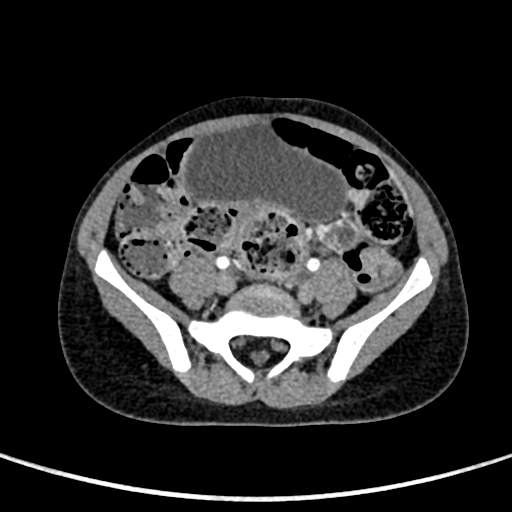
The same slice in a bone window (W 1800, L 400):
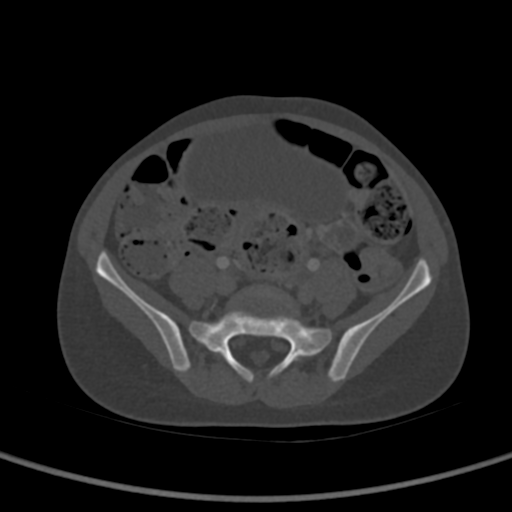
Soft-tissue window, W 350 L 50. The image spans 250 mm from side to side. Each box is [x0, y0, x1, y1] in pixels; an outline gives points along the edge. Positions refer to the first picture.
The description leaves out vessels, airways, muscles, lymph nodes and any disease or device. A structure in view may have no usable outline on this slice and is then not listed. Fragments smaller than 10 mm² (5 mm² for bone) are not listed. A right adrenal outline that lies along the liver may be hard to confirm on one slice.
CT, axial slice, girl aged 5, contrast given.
Anatomy:
| Structure | Location |
|---|---|
| Small intestine | outline 180,137 192,137 193,140 183,159 180,169 180,177 177,178 173,174 161,148 167,142; outline 338,219 345,219 353,223 361,232 361,236 351,246 344,248 339,253 325,254 319,252 315,248 319,234 329,223; 4.6 cm² |
| Large intestine | outline 152,152 164,157 192,209 200,205 234,206 242,213 231,247 211,253 191,247 192,255 162,276 143,278 132,273 120,261 114,226 118,196 126,178 138,161; outline 275,117 293,118 347,138 356,147 378,155 395,174 411,208 413,227 407,236 388,249 402,266 401,274 391,284 373,292 359,287 340,257 344,250 352,248 361,239 370,239 356,221 348,183 335,166 282,140 270,124; 44.4 cm² |
| Urinary bladder | outline 249,122 262,122 284,144 339,172 347,189 343,208 330,219 311,222 265,203 218,204 191,197 184,187 183,166 192,145 205,134; 25.9 cm² |
| Rectum | outline 256,209 278,210 301,223 307,254 294,276 264,280 253,278 243,270 236,239 242,220; 10.1 cm² |
| Bones | outline 102,251 107,254 120,277 137,295 148,304 168,315 175,322 190,363 190,366 185,371 176,370 173,367 162,337 149,317 120,289 95,271 98,256; outline 233,311 241,311 259,318 278,316 292,318 308,328 328,329 331,338 317,353 300,356 278,373 269,376 271,370 287,355 290,343 282,337 273,335 232,336 228,340 229,349 232,356 253,374 253,379 248,381 220,353 210,350 189,330 190,324 194,321 215,323; outline 421,258 425,260 429,268 432,278 430,283 390,312 367,336 353,359 345,377 337,381 332,381 328,376 328,371 345,331 386,308 403,289 |
| Skin surface | outline 233,96 310,98 345,108 366,121 393,145 434,192 455,238 469,328 465,355 456,376 429,403 398,417 361,424 175,426 120,415 90,397 73,377 60,344 57,306 68,243 80,208 105,172 158,128 192,108 |